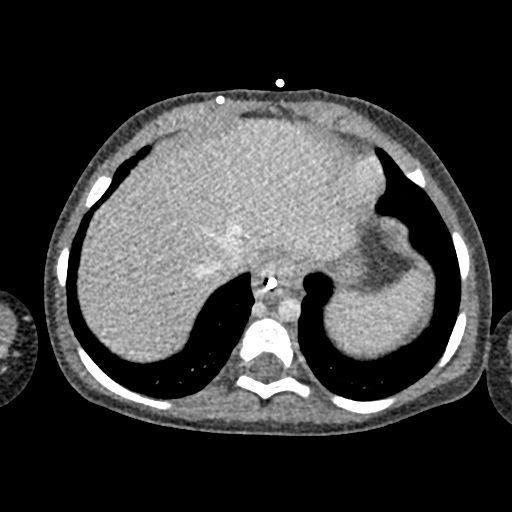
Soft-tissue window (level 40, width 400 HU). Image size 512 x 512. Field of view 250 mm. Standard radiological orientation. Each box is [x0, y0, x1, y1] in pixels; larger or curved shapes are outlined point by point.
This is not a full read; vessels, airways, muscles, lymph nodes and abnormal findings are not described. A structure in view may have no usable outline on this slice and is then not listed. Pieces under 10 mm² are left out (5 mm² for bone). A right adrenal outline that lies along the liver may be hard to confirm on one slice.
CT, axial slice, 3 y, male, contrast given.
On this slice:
Right lung: outline 88,217 75,270 75,298 89,332 111,355 124,362 147,366 182,352 209,298 235,278 248,275 253,302 247,320 225,362 200,389 179,397 156,397 136,391 112,378 82,346 68,315 66,284 72,245; outline 143,150 146,150 146,153 137,159 134,164 129,168 125,176 117,184 117,186 106,196 107,191 114,179 116,171 125,162 132,158 136,158
Liver: outline 256,119 297,124 331,148 334,155 329,172 330,203 339,216 356,224 358,234 355,242 329,259 312,257 287,247 265,248 245,268 207,295 185,338 173,351 149,360 120,355 92,329 80,302 80,263 94,218 137,171 170,146 214,128
Spinal canal: [252, 353, 281, 381]
Esophagus: [252, 254, 301, 300]
Left lung: outline 378,149 385,152 402,173 427,195 445,224 457,259 460,293 451,332 432,367 390,395 362,400 335,393 317,378 300,348 298,322 302,301 307,294 304,279 318,273 331,284 331,294 321,308 323,332 331,345 346,358 359,362 379,360 412,343 430,325 434,314 436,273 426,257 412,245 407,225 397,217 378,210 387,180 376,152
Spleen: outline 412,269 424,274 425,294 415,323 399,341 382,351 363,355 345,351 334,343 326,328 325,313 338,290 347,288 363,294 375,292 389,286
Heart: outline 351,144 367,146 377,159 382,172 382,185 374,206 368,213 357,218 349,218 339,213 332,203 330,191 331,173 336,157 342,148
Stomach: [333, 247, 367, 285]
Large intestine: [381, 222, 403, 249]
Bones: [58, 250, 67, 283]; outline 81,352 84,352 102,372 121,387 143,398 156,402 164,402 167,404 167,406 161,408 139,401 135,401 124,397 107,388 99,382 87,369 82,361 80,355; [86, 177, 109, 205]; outline 242,376 246,376 264,384 269,384 283,378 291,378 305,386 308,389 308,392 307,394 302,395 292,390 283,390 273,393 267,397 263,397 256,392 241,386 238,383 238,380; [241, 319, 291, 364]; outline 337,397 357,402 374,402 380,400 389,400 390,403 384,408 377,411 360,413 351,411 338,405 335,402 335,399; [409, 170, 423, 184]; outline 461,315 465,317 465,326 463,334 451,356 443,363 442,359 454,326; [453, 234, 469, 276]
Skin surface: outline 240,88 274,92 323,90 359,98 402,120 431,147 459,189 477,226 489,265 493,302 500,311 511,315 510,419 478,389 400,421 355,433 238,435 192,431 135,419 90,401 70,384 48,353 39,357 25,386 12,399 1,403 1,291 31,307 40,304 52,234 70,193 100,147 131,116 157,102 194,92